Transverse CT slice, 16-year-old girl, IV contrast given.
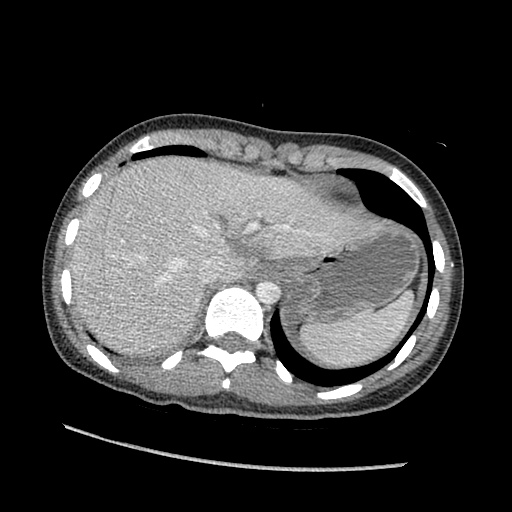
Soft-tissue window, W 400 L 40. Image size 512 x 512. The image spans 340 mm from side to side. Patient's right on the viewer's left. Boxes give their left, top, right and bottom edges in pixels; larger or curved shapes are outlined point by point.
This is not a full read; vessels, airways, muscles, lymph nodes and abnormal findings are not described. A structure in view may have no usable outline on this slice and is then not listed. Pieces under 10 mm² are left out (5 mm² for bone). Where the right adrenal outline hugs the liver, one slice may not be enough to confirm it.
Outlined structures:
[{"structure": "liver", "location": ["outline (161, 158) (206, 160) (245, 173) (289, 178) (338, 208) (378, 222) (380, 227) (318, 255) (257, 261) (235, 281) (205, 288) (190, 332) (176, 345) (150, 354) (121, 353) (103, 344) (80, 315) (72, 275) (74, 245) (85, 210) (102, 185) (131, 166)"], "area": "152.1 cm²"},
{"structure": "right lung", "location": ["outline (176, 145) (192, 146) (201, 151) (202, 154) (197, 156) (162, 154) (141, 157) (138, 159) (135, 158) (135, 156) (141, 152) (146, 152) (163, 146)"], "area": "2.4 cm²"},
{"structure": "spinal canal", "location": ["left=218, top=331, right=242, bottom=351"]},
{"structure": "esophagus", "location": ["left=254, top=259, right=297, bottom=283"], "area": "3.8 cm²"},
{"structure": "left lung", "location": ["outline (275, 316) (279, 321) (279, 327) (292, 350) (316, 368) (331, 372) (353, 370) (369, 366) (388, 355) (392, 355) (390, 359) (380, 367) (354, 381) (348, 383) (334, 383) (332, 385) (320, 385) (299, 377) (290, 370) (278, 356) (272, 338) (271, 325) (272, 319)", "outline (343, 170) (368, 170) (376, 172) (398, 186) (419, 207) (427, 230) (432, 258) (431, 266) (424, 240) (406, 224) (373, 211) (364, 202) (356, 181) (344, 175) (342, 173)"], "area": "19.7 cm²"},
{"structure": "stomach", "location": ["outline (396, 228) (411, 235) (419, 256) (412, 280) (400, 293) (380, 306) (365, 307) (344, 317) (312, 319) (299, 314) (297, 306) (301, 284) (297, 259) (314, 259) (353, 240)"], "area": "34.8 cm²"},
{"structure": "spleen", "location": ["outline (408, 289) (413, 292) (413, 301) (399, 334) (383, 352) (365, 361) (348, 366) (327, 365) (314, 357) (299, 337) (300, 327) (304, 322) (336, 323) (368, 309) (377, 312)"], "area": "20.4 cm²"},
{"structure": "bones", "location": ["left=61, top=269, right=71, bottom=303", "left=65, top=219, right=79, bottom=244", "outline (94, 174) (100, 174) (100, 182) (90, 195) (85, 196) (82, 192) (84, 185)", "outline (88, 345) (92, 345) (97, 348) (110, 361) (117, 371) (113, 372) (99, 364) (89, 354) (87, 350)", "left=130, top=136, right=152, bottom=152", "left=162, top=351, right=181, bottom=369", "outline (211, 345) (222, 350) (225, 350) (230, 354) (237, 351) (244, 352) (247, 350) (252, 352) (255, 359) (249, 363) (238, 364) (232, 370) (226, 371) (218, 360) (210, 358) (201, 353)", "left=205, top=287, right=262, bottom=340", "left=222, top=379, right=229, bottom=388", "left=276, top=361, right=291, bottom=382", "outline (353, 384) (359, 384) (361, 388) (351, 395) (331, 399) (324, 399) (318, 396) (320, 392) (327, 392)", "outline (411, 336) (415, 336) (415, 342) (410, 352) (399, 364) (391, 369) (388, 369) (395, 361) (395, 358) (399, 351)", "outline (394, 168) (405, 176) (419, 191) (425, 202) (424, 207) (420, 205) (401, 186) (391, 179) (390, 176)", "left=427, top=289, right=439, bottom=317", "left=433, top=241, right=444, bottom=271"]},
{"structure": "skin surface", "location": ["outline (169, 114) (205, 114) (276, 130) (361, 136) (399, 152) (424, 173) (443, 199) (457, 232) (463, 261) (463, 296) (449, 346) (438, 366) (420, 387) (386, 409) (355, 417) (311, 421) (253, 419) (198, 413) (174, 404) (147, 403) (100, 385) (63, 361) (50, 338) (42, 301) (44, 249) (58, 206) (78, 173) (108, 142) (140, 122)"]}]